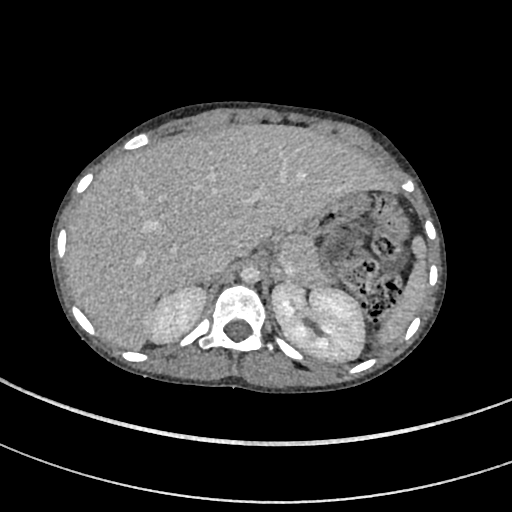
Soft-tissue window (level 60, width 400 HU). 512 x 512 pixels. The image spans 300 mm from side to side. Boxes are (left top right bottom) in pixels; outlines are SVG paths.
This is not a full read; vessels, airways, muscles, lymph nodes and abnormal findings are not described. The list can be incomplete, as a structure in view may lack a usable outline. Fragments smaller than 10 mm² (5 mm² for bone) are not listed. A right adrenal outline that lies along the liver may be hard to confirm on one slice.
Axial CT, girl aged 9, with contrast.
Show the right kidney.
Outline M189 286H199L206 292L203 309L193 327L185 335L169 343H155L151 341L143 329L144 317L148 310L155 302L167 294Z.
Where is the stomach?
Outline M359 190L366 191L371 198L369 206L360 215L315 236L311 235L306 230L304 227V221L308 217L341 196L349 192Z.
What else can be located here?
Liver: outline M236 124L285 125L337 136L373 158L395 179L399 189L357 187L337 195L256 243L245 257L199 281L161 294L141 316L143 345L138 350L116 347L92 323L68 282L67 237L77 204L94 180L120 156L184 132Z
Right adrenal: outline M221 272L226 273L225 277L219 283L210 302L208 303L210 291L204 285V283L211 276Z
Vertebral canal: outline M234 320L242 321L246 323L249 327L248 334L242 339L237 340L231 338L225 330L226 326L231 321Z
Left kidney: outline M283 282L299 286L306 295L316 287L335 288L349 294L357 303L363 318L364 343L360 354L347 362L332 363L296 348L280 328L272 304V290Z
Pancreas: outline M292 233L304 235L313 242L317 249V263L327 276L329 280L328 283L315 284L307 287L297 280L292 264L280 252V244L288 235Z
Small bowel: outline M347 225H354L358 227L363 231L364 234L361 238L353 242L337 261L334 270L337 283L334 284L326 270L320 263L319 243L326 233Z; outline M406 247L409 249V254L401 268L394 270H383L381 268V264L383 261H393L401 254Z
Large bowel: outline M382 193L391 194L399 200L411 222V231L394 258L379 261L378 268L382 274L398 272L401 275L404 290L387 316L381 322L371 324L355 295L338 278L337 268L356 244L372 235L374 222L370 211Z
Spleen: outline M417 235L424 240L426 245L427 276L423 298L408 326L391 343L382 346L379 344L382 328L402 300L416 264V256L412 247V242Z
Bone: (57 230 66 256); (72 307 94 334); (77 174 92 192); (123 352 146 361); (125 134 147 149); outline M205 319L209 323L207 331L198 336L190 343L181 345V341Z; outline M235 286H243L252 290L257 295L263 308L264 318L259 332L261 345L257 349L246 351L220 345L201 346L199 341L208 336L212 331L214 323L213 314L218 298L226 289Z with a hole M235 317L243 318L249 323L254 332L237 343L233 342L222 330L223 326Z; (277 338 301 359); (350 359 375 372); (402 181 413 191); (405 318 419 339); (425 221 435 239); (429 265 437 285)
Body surface (skin): outline M233 100L327 110L365 122L397 148L429 196L445 247L443 299L421 341L402 360L373 379L323 393H259L246 389L167 383L114 365L89 346L68 321L54 286L50 235L58 208L73 181L104 150L147 120L183 106Z